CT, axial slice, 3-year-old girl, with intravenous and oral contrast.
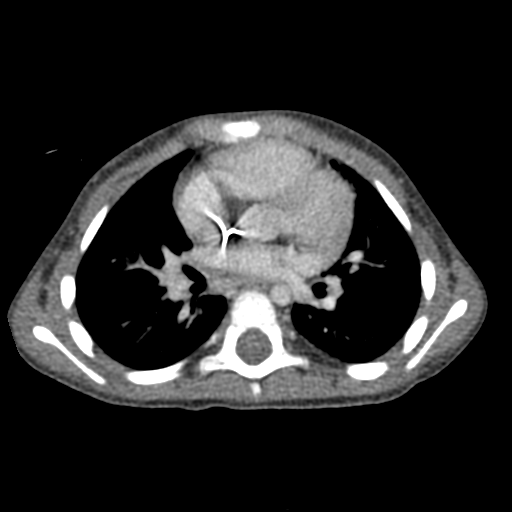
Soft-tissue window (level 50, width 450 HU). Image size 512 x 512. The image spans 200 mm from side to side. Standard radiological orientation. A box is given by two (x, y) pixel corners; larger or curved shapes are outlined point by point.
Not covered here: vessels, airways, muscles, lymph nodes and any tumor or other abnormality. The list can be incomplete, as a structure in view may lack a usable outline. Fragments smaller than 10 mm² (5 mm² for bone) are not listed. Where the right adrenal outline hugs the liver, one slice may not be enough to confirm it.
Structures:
- Spinal canal: outline (248, 332) (260, 334) (269, 345) (268, 353) (259, 361) (248, 362) (241, 357) (237, 350) (237, 344) (240, 338)
- Right lung: outline (187, 150) (191, 156) (177, 173) (170, 203) (190, 246) (176, 253) (162, 243) (159, 250) (163, 262) (158, 267) (148, 263) (140, 252) (135, 258) (125, 256) (122, 270) (144, 270) (153, 276) (164, 290) (159, 299) (179, 307) (175, 320) (186, 330) (203, 313) (198, 304) (203, 296) (224, 298) (225, 311) (207, 338) (188, 354) (162, 367) (140, 369) (108, 354) (87, 329) (76, 303) (76, 276) (94, 238) (120, 199) (155, 168); (184, 267)-(204, 293)
- Left lung: outline (343, 167) (352, 170) (376, 191) (411, 242) (419, 265) (419, 300) (411, 321) (392, 345) (366, 361) (348, 361) (325, 350) (302, 334) (292, 319) (295, 305) (326, 312) (337, 308) (344, 288) (343, 278) (331, 270) (335, 265) (347, 265) (349, 274) (357, 272) (362, 265) (385, 267) (382, 261) (379, 263) (366, 257) (370, 246) (367, 237) (365, 247) (348, 250) (358, 193) (353, 182) (342, 173)
- Heart: outline (252, 138) (282, 140) (310, 150) (333, 165) (347, 182) (352, 199) (352, 222) (347, 240) (339, 256) (316, 273) (289, 279) (243, 273) (205, 255) (184, 232) (174, 206) (174, 191) (182, 173) (203, 155)
- Esophagus: (235, 277)-(265, 288)
- Bones: outline (35, 326) (42, 326) (48, 329) (73, 356) (87, 368) (101, 377) (103, 379) (103, 382) (99, 383) (91, 378) (59, 348) (53, 344) (38, 339) (33, 333) (33, 329); (60, 277)-(75, 307); (69, 322)-(92, 356); outline (103, 208) (106, 209) (106, 212) (100, 225) (87, 246) (84, 249) (82, 249) (80, 246) (86, 230) (92, 220); (129, 364)-(178, 384); outline (247, 292) (261, 294) (268, 300) (273, 310) (274, 320) (281, 332) (284, 351) (290, 356) (304, 359) (306, 363) (279, 367) (261, 377) (247, 377) (228, 368) (206, 371) (200, 367) (202, 361) (210, 356) (215, 356) (222, 349) (226, 331) (232, 323) (234, 305) (239, 297) with a hole (252, 326) (259, 327) (268, 336) (273, 349) (272, 354) (257, 365) (246, 364) (235, 353) (238, 336) (246, 328); (209, 334)-(218, 343); (223, 121)-(259, 137); (252, 384)-(259, 393); (349, 362)-(386, 379); outline (377, 181) (385, 187) (405, 213) (410, 223) (408, 229) (385, 201) (376, 185); (404, 317)-(427, 352); outline (461, 299) (466, 302) (465, 311) (460, 316) (448, 323) (438, 334) (419, 361) (413, 367) (408, 368) (407, 365) (409, 361) (419, 352) (432, 336) (446, 317) (451, 307); (421, 262)-(435, 299)
- Skin surface: outline (240, 110) (295, 110) (322, 116) (365, 136) (405, 171) (483, 287) (485, 313) (467, 346) (440, 371) (398, 397) (369, 405) (329, 409) (130, 407) (81, 393) (35, 369) (22, 355) (14, 337) (10, 321) (12, 302) (86, 183) (117, 154) (158, 130) (194, 116)